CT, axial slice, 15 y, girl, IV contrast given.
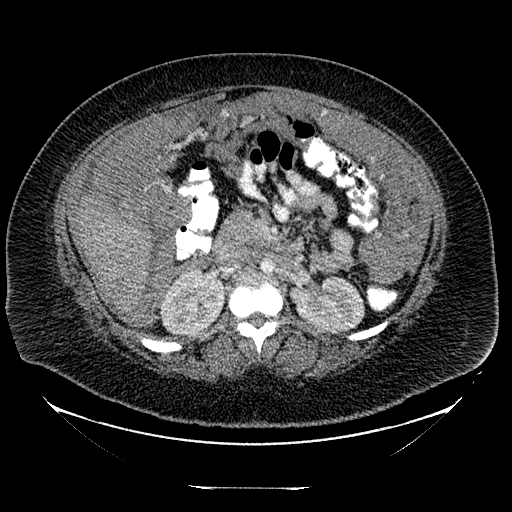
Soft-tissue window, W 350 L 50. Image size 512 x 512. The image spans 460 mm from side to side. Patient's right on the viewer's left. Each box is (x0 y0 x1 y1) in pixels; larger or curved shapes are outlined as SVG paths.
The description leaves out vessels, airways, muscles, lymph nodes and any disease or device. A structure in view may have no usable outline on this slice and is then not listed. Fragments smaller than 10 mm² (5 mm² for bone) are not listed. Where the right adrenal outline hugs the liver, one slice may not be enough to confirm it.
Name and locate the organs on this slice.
- Spinal canal: (248 311 265 327)
- Liver: outline M85 190L102 195L126 221L146 225L151 231L148 282L142 296L128 312L121 311L105 295L81 250L76 220L80 195Z
- Pancreas: (228 209 254 241)
- Duodenum: outline M225 220L226 225L231 234L239 242H248L256 238L281 243L288 239H291L293 241L298 236H301L304 247L303 249L291 255L269 250L258 256H254L247 246L233 240L227 242L211 252L221 225Z
- Small intestine: outline M261 129L276 130L295 142L298 152L295 168L338 203L335 225L353 239L351 258L355 263L351 268L329 273L314 270L310 253L317 244L323 243L320 220L311 213L301 212L279 223L261 204L235 186L224 168L245 155Z
- Large intestine: outline M198 157L207 160L209 163L211 178L214 182L216 194L220 199V206L214 229L210 234L213 240L208 254L195 252L186 260L178 262L175 260L177 229L180 224L188 222L192 214L190 197L179 194L178 188L188 177L190 163Z; outline M284 111L315 122L328 140L357 156L369 167L381 194L378 222L373 233H359L348 226L347 217L351 207L344 191L305 167L300 148L283 117Z; (366 284 399 313)
- Right kidney: outline M189 270H199L214 275L223 286L224 302L220 313L208 326L193 334L176 335L169 332L162 322L161 303L173 282Z
- Left kidney: outline M330 277L341 278L350 284L358 293L364 310L362 319L355 326L336 334L323 331L305 321L297 313L296 305L289 295L292 287L311 296L318 295L321 292L323 281Z
- Skeleton: (142 339 180 352); (229 283 282 317); outline M271 321L276 322L277 324L274 329L275 330L273 333L266 336L259 352L256 348L254 340L250 336L243 335L238 329V325L240 323L245 322L258 329L266 322Z; outline M383 323L386 324L384 328L373 335L361 339H351L349 337L353 334L368 330Z
- Outer skin contour: outline M225 52L302 54L352 66L407 95L445 132L482 190L494 241L498 332L490 354L475 371L389 409L352 421L289 429H226L165 421L105 401L22 357L5 306V237L17 191L41 147L77 106L109 84L171 60Z